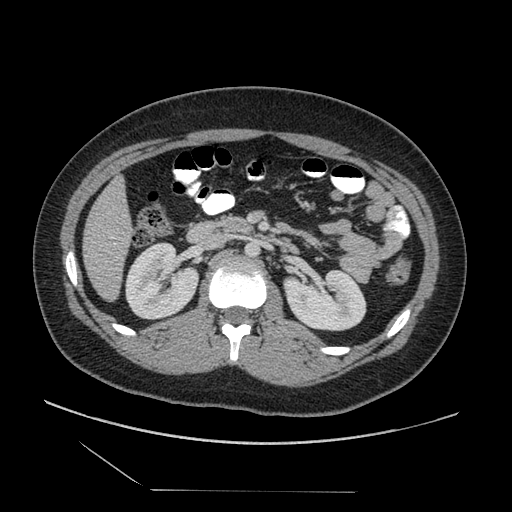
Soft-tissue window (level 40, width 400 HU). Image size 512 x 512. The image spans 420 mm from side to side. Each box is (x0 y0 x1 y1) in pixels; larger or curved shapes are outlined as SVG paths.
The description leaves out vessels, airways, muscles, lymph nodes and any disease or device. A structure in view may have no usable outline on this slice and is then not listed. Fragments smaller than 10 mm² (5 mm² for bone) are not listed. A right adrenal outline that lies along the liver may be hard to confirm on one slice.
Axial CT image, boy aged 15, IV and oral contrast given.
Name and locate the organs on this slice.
| Organ or tissue | Where |
|---|---|
| Spinal canal | outline M233 305L242 306L247 311L246 318L239 323L232 322L226 317L225 314L226 309L229 306Z |
| Liver | outline M118 175L125 179L133 234L124 261L119 292L116 299L110 301L98 292L86 270L83 258V232L95 200L104 187Z |
| Pancreas | outline M230 216H238L247 221L251 226L249 231L246 232L240 229H225L222 226L223 221Z |
| Duodenum | outline M204 220L221 221V226L217 230L195 243H189L186 239L187 230L193 224Z; outline M261 234L287 239L298 248L299 253H293L288 247L284 245L270 243L261 238Z |
| Small intestine | outline M210 144L228 148L235 161L230 169L218 166L214 171L205 170L201 174V178L207 184L229 189L236 199V205L233 208L212 217L208 216L188 197L178 198L169 189L172 156L178 150L188 146Z; outline M252 158H261L267 164L266 178L261 182H252L246 179V164Z; outline M308 155L323 158L333 166L343 162L352 164L369 181L374 180L386 187L408 214L411 224L409 238L403 242L400 250L371 271L366 283H361L340 266L339 257L344 253L337 246L336 239L321 232L317 225L345 219L357 234L382 244L381 224L367 218L365 209L369 199L365 195L347 194L341 201H335L329 195L336 187L327 174L314 179L303 173L300 163Z |
| Large intestine | outline M150 193H154L157 199L164 206V211L173 227L174 232L171 235L153 241L141 249H135V214L137 209L142 204L144 197Z; outline M402 256L411 260L408 278L406 282L402 285H393L386 281V271L394 262L395 259Z |
| Right kidney | outline M159 243L171 244L176 252L174 259L155 273L161 288H165L177 272L188 267L196 271L197 283L192 296L182 308L165 317L147 319L138 316L130 308L126 299V281L134 260L146 249Z |
| Left kidney | outline M332 270L344 272L354 280L363 297L365 313L360 321L346 329L328 330L306 325L298 318L288 303L283 281L290 276L314 290L334 298L336 293L328 287L325 279L327 273Z |
| Bones | outline M70 252L73 256L76 269L75 284L71 280L66 268V258Z; outline M113 324L125 326L131 329L134 333L132 335L123 334L115 329Z; outline M220 268L226 274L238 273L241 276L244 275L251 278L254 276V272L259 274L266 287L264 301L257 307L253 308L242 305H231L227 307H217L214 305L209 297V287L214 274Z; outline M226 323L235 328L244 323L250 327L249 333L243 335L239 342L237 358L235 360L230 358L229 338L222 332V326Z; outline M327 347H345L348 348V350L345 353L335 355L326 353L322 350V348Z; outline M406 310L409 311V315L406 322L395 333L389 336L387 334L388 332L396 320Z |
| Skin surface | outline M229 86H273L314 92L342 100L382 118L423 152L453 201L467 257L463 296L453 325L437 353L415 377L364 407L331 417H281L221 407H187L133 395L110 387L73 365L48 331L36 294L32 251L42 205L60 171L90 139L130 112L179 94Z |